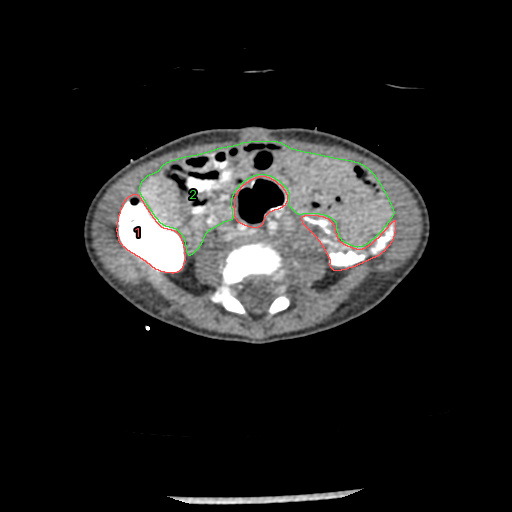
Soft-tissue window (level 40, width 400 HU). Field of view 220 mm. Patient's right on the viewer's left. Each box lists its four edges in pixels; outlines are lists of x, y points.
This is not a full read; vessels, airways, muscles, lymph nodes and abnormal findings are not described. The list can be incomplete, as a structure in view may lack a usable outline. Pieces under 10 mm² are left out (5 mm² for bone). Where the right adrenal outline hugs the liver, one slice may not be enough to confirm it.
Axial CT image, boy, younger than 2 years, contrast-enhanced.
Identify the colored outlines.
1: large bowel
2: small bowel
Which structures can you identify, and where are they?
The large bowel is at outline (132, 194) (139, 195) (162, 227) (174, 230) (180, 235) (185, 260) (179, 271) (172, 273) (155, 269) (119, 242) (116, 231) (118, 215) (124, 200); left=233, top=176, right=287, bottom=227; outline (304, 215) (318, 215) (328, 218) (334, 225) (338, 239) (344, 244) (357, 249) (364, 248) (370, 244) (394, 220) (395, 232) (390, 244) (379, 255) (346, 269) (333, 270) (329, 265) (330, 260) (324, 248) (302, 223) (301, 217); area 13.7 cm². Small bowel: outline (250, 141) (277, 141) (293, 149) (364, 165) (385, 191) (394, 211) (392, 217) (368, 243) (353, 246) (341, 240) (336, 223) (330, 217) (318, 213) (296, 213) (289, 206) (287, 189) (273, 177) (257, 174) (245, 180) (233, 193) (232, 219) (210, 229) (199, 247) (188, 255) (182, 235) (175, 228) (160, 223) (146, 204) (139, 192) (141, 181) (171, 160); area 28.5 cm². Bone at left=212, top=287, right=244, bottom=313; left=223, top=244, right=280, bottom=284; left=269, top=296, right=289, bottom=313. Body surface (skin) at outline (228, 128) (307, 128) (326, 132) (358, 144) (396, 168) (415, 187) (427, 212) (427, 239) (413, 268) (364, 313) (324, 331) (265, 343) (228, 341) (191, 333) (155, 319) (130, 303) (102, 278) (88, 254) (84, 228) (94, 197) (119, 170) (151, 150) (189, 134).